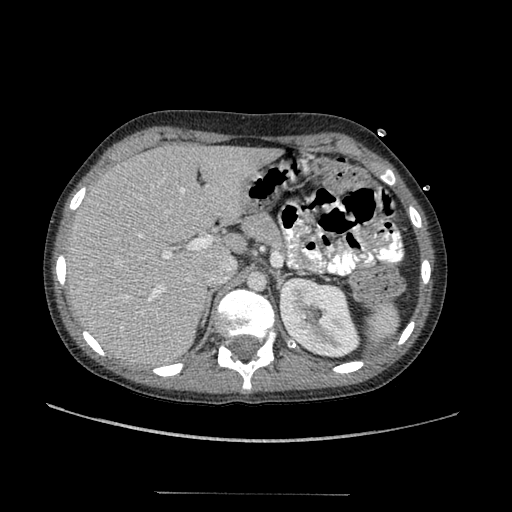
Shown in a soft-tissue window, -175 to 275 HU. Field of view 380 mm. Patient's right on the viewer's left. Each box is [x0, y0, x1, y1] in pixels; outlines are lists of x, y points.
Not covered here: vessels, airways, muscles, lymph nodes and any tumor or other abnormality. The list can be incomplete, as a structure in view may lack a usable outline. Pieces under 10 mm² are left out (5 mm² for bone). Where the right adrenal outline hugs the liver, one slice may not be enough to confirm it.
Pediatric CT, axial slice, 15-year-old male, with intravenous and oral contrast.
On this slice:
Vertebral canal at [231, 335, 259, 358]. Liver: outline 165,145 217,145 284,151 254,168 243,180 238,200 244,212 238,220 227,225 215,224 190,238 183,246 187,251 220,245 237,263 227,281 207,287 203,313 189,347 167,364 132,368 108,355 72,312 66,286 66,238 87,192 110,167. Spleen: [370, 302, 399, 342]. The stomach is at [240, 158, 305, 210]. Pancreas at [243, 212, 281, 249]. The small bowel is at outline 318,187 338,196 360,189 386,189 395,203 395,222 404,252 401,261 378,261 344,275 299,271 289,267 278,210 287,197. Large bowel: [311, 155, 374, 194]; [349, 264, 407, 309]. The right adrenal is at outline 217,286 220,287 213,293 209,312 204,327 201,331 199,327 206,310 208,290 210,288. Left adrenal: outline 270,270 278,270 290,275 287,275 281,281 279,287 275,292 275,275. Left kidney at outline 293,278 336,286 343,292 359,338 354,349 338,356 322,355 302,346 289,334 281,315 280,294 284,282. Bone: [56, 256, 65, 282]; outline 83,188 85,190 83,198 79,205 73,209 70,206 70,203 76,193; outline 85,332 88,333 99,344 103,351 102,354 95,351 85,340; [154, 364, 181, 376]; outline 235,290 245,290 261,296 269,303 273,311 273,323 267,331 274,334 271,345 273,358 266,365 257,368 252,373 250,387 247,389 243,386 244,379 238,371 219,364 218,351 221,347 224,347 231,353 230,357 233,361 237,360 247,364 258,358 258,351 266,342 268,334 257,337 248,333 236,335 229,333 229,329 235,324 240,326 245,321 238,318 232,321 218,310 218,306 227,294; [334, 362, 362, 373]; [382, 170, 394, 184]; [399, 323, 413, 343]; [410, 208, 421, 227]; [421, 261, 429, 282]. The body surface (skin) is at outline 163,110 209,110 241,115 328,114 355,122 381,136 425,191 441,230 447,263 439,316 426,343 406,368 382,387 354,397 307,403 196,405 139,395 95,376 74,358 54,325 44,287 44,250 52,213 69,181 104,139 134,118.